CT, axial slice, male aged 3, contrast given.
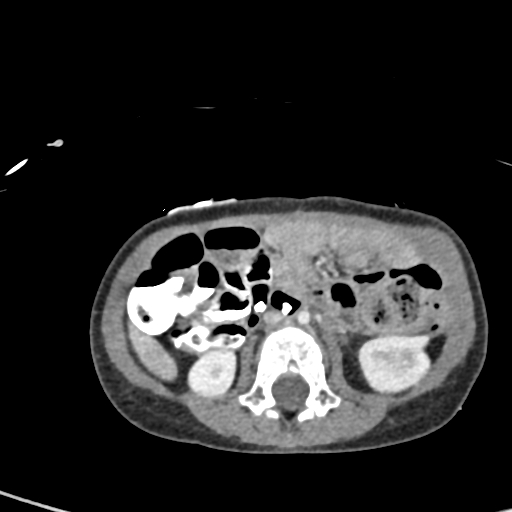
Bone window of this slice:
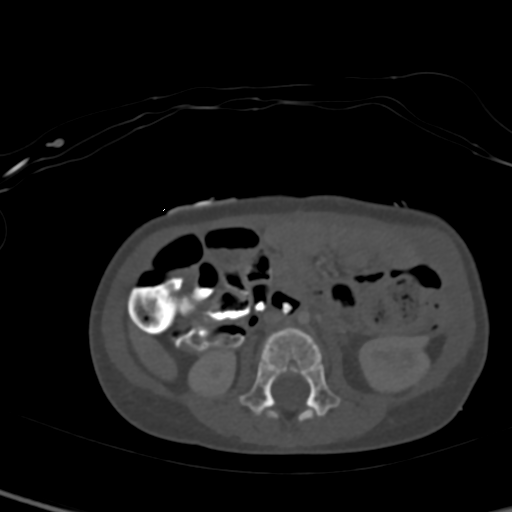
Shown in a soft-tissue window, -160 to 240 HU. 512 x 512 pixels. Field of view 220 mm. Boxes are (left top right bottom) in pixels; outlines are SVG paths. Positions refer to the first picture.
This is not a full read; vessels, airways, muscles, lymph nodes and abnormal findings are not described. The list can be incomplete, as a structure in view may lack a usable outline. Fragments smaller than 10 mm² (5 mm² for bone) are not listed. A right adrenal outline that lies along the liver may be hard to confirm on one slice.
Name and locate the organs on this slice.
The liver is at outline M127 322H129L144 335L155 340L171 355L177 371L176 377L173 380H165L151 372L143 365L132 345Z. Small intestine: outline M286 220L359 225L398 232L435 260L443 272L444 286L429 291L404 275L380 282L361 302L359 314L364 328L359 332L340 325L310 305L289 318L272 309L259 313L253 309L252 292L242 269L217 264L206 251L202 232L227 224H249L262 229L267 223Z. Large intestine at outline M189 231L199 235L205 253L214 264L222 269H239L250 292L251 308L260 322L237 349L211 348L200 354L188 353L169 341L167 331L158 335L147 334L128 317L127 298L138 273L167 239Z; outline M402 277L416 283L427 292H445L448 299V316L445 329L441 333H381L374 331L365 323L361 311L367 296L381 284Z. The right kidney is at (187 350 235 397). Left kidney: outline M420 335L428 337L425 352L430 363L424 376L402 391L387 393L373 389L368 384L360 366L359 351L362 345L369 340L385 336Z. The skeleton is at outline M286 327L298 328L310 335L319 348L325 382L332 394L339 398V403L330 407L322 416L315 413L311 418L301 421L298 419L307 408L305 403L310 387L300 373L293 371L282 372L276 377L271 385L275 403L258 415L239 400V397L249 393L254 385L266 339L273 332Z. The outer skin contour is at outline M268 196H337L402 206L439 218L459 236L479 277L487 313L488 337L481 370L463 404L446 423L421 437L368 450L244 453L154 435L133 424L113 405L96 373L89 328L96 292L120 247L139 228L176 208L208 200Z.